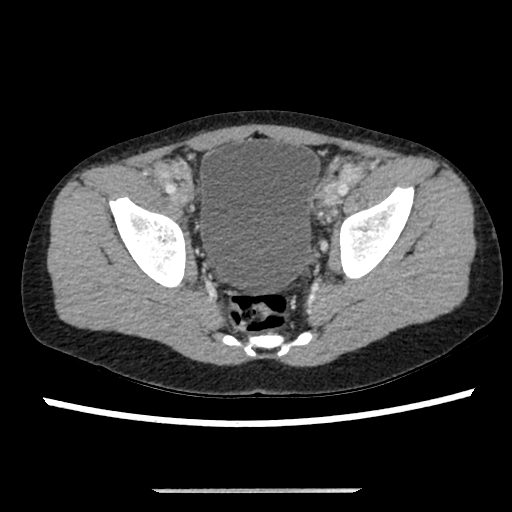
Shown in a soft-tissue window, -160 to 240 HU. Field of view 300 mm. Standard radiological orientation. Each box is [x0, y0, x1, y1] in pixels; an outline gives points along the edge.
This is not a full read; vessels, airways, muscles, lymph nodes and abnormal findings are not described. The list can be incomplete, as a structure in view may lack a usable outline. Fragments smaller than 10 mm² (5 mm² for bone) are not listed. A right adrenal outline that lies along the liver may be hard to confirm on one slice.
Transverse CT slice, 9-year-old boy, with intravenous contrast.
On this slice:
| Label | Position |
|---|---|
| Urinary bladder | outline 258,138 307,146 320,163 309,195 310,244 305,265 287,285 263,292 238,289 221,279 208,258 200,231 201,163 204,155 223,144; 53.0 cm² |
| Large intestine | [226, 290, 288, 317]; 4.4 cm² |
| Rectum | outline 227,307 238,312 243,319 250,319 266,314 287,314 288,320 286,324 283,326 268,331 242,332 234,329 230,325 227,317; 3.3 cm² |
| Bones | outline 122,197 127,197 149,212 169,218 181,230 184,239 185,266 184,274 177,285 164,286 157,282 132,257 120,235 109,204 110,201; [223, 336, 239, 345]; outline 266,335 279,336 282,340 278,345 272,347 264,347 253,344 251,346 251,349 255,355 252,356 245,351 244,349 251,342 251,338; outline 303,333 309,333 311,335 311,338 307,343 302,345 290,345 285,353 282,355 278,355 278,352 282,348 282,346 291,344; outline 397,187 413,189 412,204 404,226 394,244 373,268 358,278 349,277 341,264 339,234 342,224 350,216 383,201 |
| Skin surface | outline 243,110 284,110 339,120 416,142 452,163 479,194 497,236 503,284 501,300 492,319 447,355 417,371 375,387 321,397 183,395 130,381 57,353 39,342 24,317 21,274 26,246 38,212 58,182 80,162 114,144 202,116 |